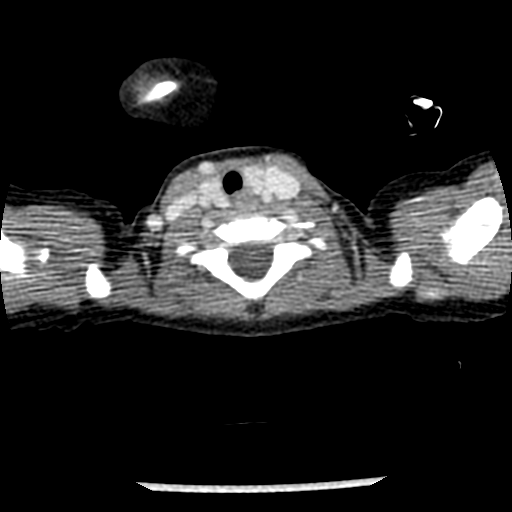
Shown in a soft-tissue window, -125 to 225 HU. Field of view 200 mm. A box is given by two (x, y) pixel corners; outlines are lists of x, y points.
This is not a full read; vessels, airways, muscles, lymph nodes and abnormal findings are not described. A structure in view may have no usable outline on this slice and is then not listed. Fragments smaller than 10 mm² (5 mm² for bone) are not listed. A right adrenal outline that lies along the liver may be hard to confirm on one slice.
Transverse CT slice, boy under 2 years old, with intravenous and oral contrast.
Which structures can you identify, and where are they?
| Structure | Location |
|---|---|
| Spinal canal | outline (256, 240) (265, 240) (271, 244) (273, 249) (271, 263) (267, 272) (262, 277) (258, 279) (242, 278) (237, 275) (230, 266) (229, 250) (234, 244) (252, 242) |
| Esophagus | (233, 191)-(257, 207) |
| Bones | outline (2, 234) (11, 242) (20, 246) (23, 250) (23, 255) (25, 258) (22, 262) (24, 265) (24, 276) (17, 277) (19, 275) (18, 273) (13, 273) (7, 270) (3, 270) (1, 268) (0, 246); (38, 249)-(48, 261); (86, 264)-(109, 297); (147, 81)-(175, 99); (177, 244)-(193, 254); outline (290, 242) (306, 246) (311, 253) (296, 260) (263, 295) (256, 298) (246, 297) (228, 283) (215, 276) (205, 266) (191, 260) (195, 254) (217, 248) (224, 244) (222, 247) (227, 251) (227, 264) (230, 269) (244, 281) (253, 283) (262, 280) (271, 267) (274, 260) (275, 246) (279, 243); outline (255, 216) (266, 218) (268, 221) (274, 218) (284, 224) (285, 227) (269, 240) (248, 240) (231, 244) (214, 232) (222, 224) (228, 224) (237, 218) (245, 219); (311, 238)-(324, 248); (390, 252)-(411, 286); outline (487, 197) (493, 198) (502, 209) (502, 218) (499, 227) (493, 237) (466, 263) (459, 263) (449, 255) (450, 248) (448, 246) (450, 243) (444, 240) (442, 234) (448, 231) (475, 202) |
| Skin surface | outline (237, 146) (270, 146) (297, 154) (314, 175) (362, 210) (378, 190) (400, 176) (445, 170) (473, 154) (487, 153) (501, 186) (511, 241) (509, 288) (503, 312) (496, 317) (470, 322) (422, 322) (405, 315) (391, 314) (257, 337) (196, 333) (132, 321) (84, 324) (71, 331) (17, 328) (11, 324) (4, 297) (6, 273) (1, 269) (0, 242) (4, 233) (6, 201) (12, 187) (78, 190) (111, 202) (129, 221) (153, 199) (167, 174) (178, 163) (196, 154); outline (162, 57) (194, 59) (215, 73) (219, 81) (217, 106) (212, 120) (202, 129) (172, 129) (131, 117) (122, 108) (118, 93) (124, 79) (142, 63) |